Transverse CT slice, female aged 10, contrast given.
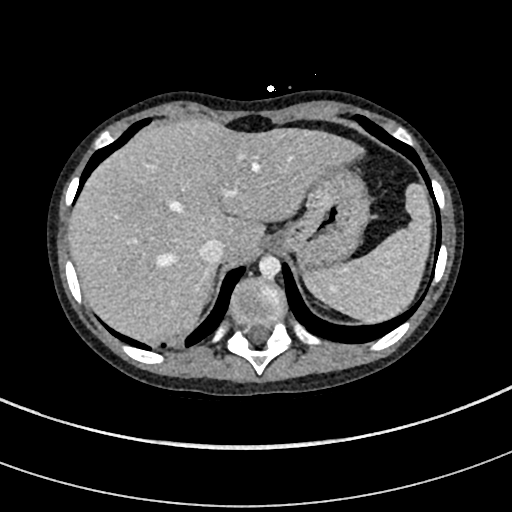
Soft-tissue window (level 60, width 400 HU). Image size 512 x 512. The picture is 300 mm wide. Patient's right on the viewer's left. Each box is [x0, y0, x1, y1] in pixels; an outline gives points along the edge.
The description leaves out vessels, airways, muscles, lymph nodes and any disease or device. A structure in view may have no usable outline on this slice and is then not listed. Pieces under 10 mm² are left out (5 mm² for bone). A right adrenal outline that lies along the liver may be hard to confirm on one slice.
On this slice:
| Label | Position |
|---|---|
| Liver | outline 194,119 214,120 243,133 262,133 279,128 314,130 354,142 365,152 358,161 324,173 311,186 292,216 266,223 257,253 249,262 233,265 221,262 217,265 199,315 181,337 146,342 109,325 85,301 69,244 70,221 87,181 105,160 149,128 |
| Right lung | outline 141,120 148,120 148,123 141,127 125,143 102,160 81,184 82,173 91,156 97,150 114,142 130,126; [116, 334, 138, 345]; outline 236,268 243,268 244,270 233,287 229,297 227,309 222,319 211,333 196,343 189,345 186,342 187,338 209,315 216,303 225,276 231,270 |
| Right adrenal | [205, 282, 214, 304] |
| Vertebral canal | [247, 326, 268, 344] |
| Stomach | outline 335,169 350,170 363,181 369,206 365,229 355,248 340,263 308,267 299,272 297,256 293,252 267,248 262,241 266,235 298,220 308,206 316,182 |
| Left lung | outline 285,265 291,273 295,287 305,307 314,316 329,324 336,326 375,326 397,318 410,310 412,310 412,312 386,333 368,341 349,343 317,335 307,329 306,326 296,318 290,307 284,280 283,267; outline 358,117 365,117 370,122 384,130 391,137 412,148 419,159 423,173 421,173 417,165 412,160 400,151 385,143 369,131 367,131 357,119 |
| Spleen | outline 412,183 421,185 427,196 430,236 419,284 407,305 382,319 363,321 331,307 311,293 303,280 306,270 338,266 357,259 408,224 411,217 405,205 406,190 |
| Bone | [65, 178, 78, 204]; outline 68,262 71,263 78,280 80,290 79,301 74,297 68,285 65,271 65,266; [96, 132, 113, 147]; outline 124,346 156,353 162,357 162,360 158,363 145,363 138,361 129,356 124,351; [214, 328, 223, 340]; outline 279,323 282,324 285,328 290,342 283,351 273,357 266,364 260,374 247,359 234,353 228,348 228,341 236,332 239,332 247,341 247,346 250,350 264,351 268,348 267,341 272,335 275,326; [263, 287, 277, 302]; [296, 325, 318, 343]; outline 406,323 409,325 408,328 398,340 382,349 378,350 372,348 372,346 384,336; [394, 128, 411, 144]; [432, 180, 444, 207]; [435, 246, 446, 281] |
| Body surface (skin) | outline 302,90 347,92 392,112 402,118 445,165 463,209 463,252 455,284 439,317 422,338 396,361 350,383 319,391 222,397 161,389 123,373 103,359 76,332 54,287 46,247 46,220 52,193 64,165 84,139 104,121 159,94 200,92 249,101 272,99 |